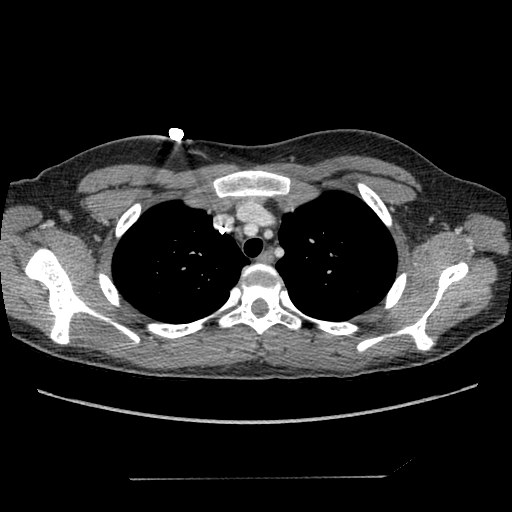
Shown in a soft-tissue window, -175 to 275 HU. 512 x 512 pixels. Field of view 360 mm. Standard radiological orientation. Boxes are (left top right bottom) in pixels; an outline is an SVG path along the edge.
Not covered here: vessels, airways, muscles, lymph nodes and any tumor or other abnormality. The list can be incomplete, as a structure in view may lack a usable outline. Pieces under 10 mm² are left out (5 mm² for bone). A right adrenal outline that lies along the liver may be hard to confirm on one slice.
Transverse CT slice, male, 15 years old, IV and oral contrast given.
Anatomy:
| Organ or tissue | Where |
|---|---|
| Right lung | outline M171 201L203 211L211 218L212 227L220 234L230 236L248 260L241 267L225 301L211 313L185 323L162 321L135 307L120 292L112 274L114 253L127 231L148 210Z |
| Spinal canal | (252 298 268 317) |
| Esophagus | (259 250 273 263) |
| Left lung | outline M326 192L349 194L370 208L389 233L397 259L393 281L385 294L374 305L338 321L319 319L301 311L290 298L280 274V260L285 253L280 244L282 219Z |
| Bones | outline M39 249H46L55 256L67 274L74 294L86 306L104 317L111 318L114 322L135 334L139 341H134L112 324L94 318L92 314L83 311H76L72 314L68 326V341L59 343L54 340L50 334L55 325L53 319L56 317L53 313H50L49 290L39 280L29 277L25 271L28 262Z; outline M101 274L106 276L115 288L118 298L117 305L111 303L102 291L99 283V276Z; outline M136 204H138L140 207V213L138 217L120 235H117L116 226L118 221L131 207Z; outline M204 318L205 319L200 324L199 329L194 332L175 338H169L154 333L149 328L151 324L181 325L189 324Z; (213 171 289 197); outline M256 264H264L274 270L275 283L280 285L279 291L286 292L289 300L299 312L287 307L282 303V299H279V306L299 319L300 323L296 329H288L280 323H275L259 333L243 322L230 326L221 325L220 320L222 317L241 305L242 297L240 296L233 305L224 309L221 308L229 299L232 290L237 288L241 294L243 293L242 273Z with a hole M260 295H266L270 300V315L266 319H255L250 314L251 305Z; outline M310 318L314 320H320L331 323L347 322L355 326L356 328L354 331L348 334H331L329 332L324 331L317 322Z; outline M462 262L466 264L468 268L466 274L457 281L452 282L445 289L437 305L426 318L424 333L432 341V344L427 349H419L415 338L410 333H405L403 336H393L385 339L383 338L361 351L357 348V346L365 340L380 337L384 334L397 333L402 331L405 327L413 325L422 317L433 303L439 287L438 281L442 271L447 267Z; outline M360 184H363L369 188L383 203L391 219V223L389 225L386 224L364 200L358 187Z; outline M402 274L405 275L404 288L397 302L388 308L386 307L388 293L394 282Z |
| Skin surface | outline M334 129L368 130L389 136L445 172L485 186L503 199L510 216V295L497 325L453 355L416 369L304 379L137 377L54 359L27 347L15 337L1 296L0 229L8 194L16 182L100 144L131 136L175 131L194 140L260 145Z |